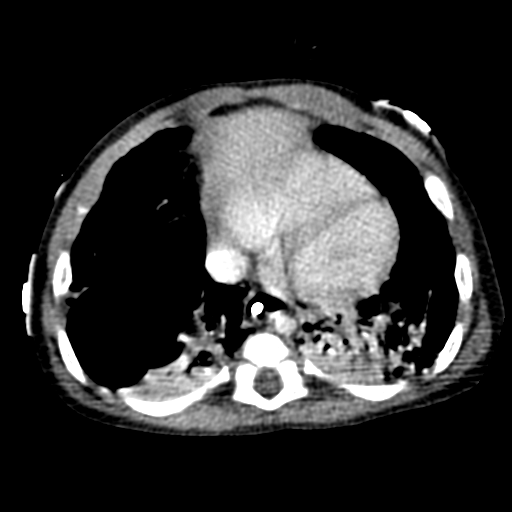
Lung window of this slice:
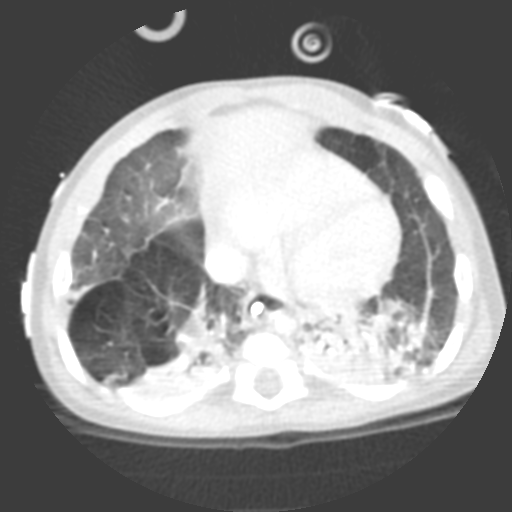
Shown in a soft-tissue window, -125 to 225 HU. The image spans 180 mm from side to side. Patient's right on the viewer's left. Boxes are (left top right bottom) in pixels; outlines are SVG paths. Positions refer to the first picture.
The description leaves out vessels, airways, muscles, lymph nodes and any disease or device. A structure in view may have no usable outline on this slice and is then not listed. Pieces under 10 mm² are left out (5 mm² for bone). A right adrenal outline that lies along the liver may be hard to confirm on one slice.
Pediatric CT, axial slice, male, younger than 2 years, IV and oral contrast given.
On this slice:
- Right lung: outline M179 128L189 135L187 142L178 150L186 159L180 182L192 189L196 204L193 214L203 224L202 266L214 282L242 291L238 312L240 321L230 327L222 314L209 327L205 303L201 300L176 336L180 349L176 357L163 365L149 367L128 385L112 387L97 382L88 374L68 335L70 301L79 295L71 287L72 250L113 166L158 132Z; 33.0 cm²
- Liver: outline M253 106L278 108L309 118L312 121L308 128L310 144L270 153L244 169L232 181L219 211L221 248L211 250L204 213V166L194 149L195 137L205 119Z; 8.7 cm²
- Heart: outline M299 149L329 154L353 168L378 191L394 216L398 247L393 263L378 284L353 299L316 303L268 287L240 270L224 245L222 215L226 197L234 184L260 162L282 152Z; 25.8 cm²
- Esophagus: (244 290 286 323); 1.4 cm²
- Spinal canal: (253 370 281 394)
- Left lung: outline M325 126L364 134L396 149L415 169L427 197L445 224L454 254L456 306L451 329L442 347L431 354L427 363L420 362L422 354L416 351L422 347L426 334L424 318L414 320L398 302L393 301L380 302L373 313L365 309V303L378 296L391 277L400 249V224L389 198L364 173L315 140L316 132Z; 14.5 cm²
- Bones: (53 252 71 295); (58 330 84 381); (78 206 87 214); outline M224 366L227 367L229 374L228 379L221 381L212 387H208L200 398L194 400L180 411L162 416L150 415L134 409L125 400L127 398L134 402L145 403L151 401H164L184 396L190 393L193 389L199 388L206 382H208L211 379L208 375L210 371L213 375H216Z; outline M264 333L277 337L288 350L283 359L295 363L297 373L301 378V385L306 390L304 395L286 401L274 409H264L234 398L237 388V368L244 364L255 365L244 356L246 343L251 337Z with a hole M263 365L275 367L284 383L282 390L271 400H266L252 388L255 372Z; (304 359 324 376); (342 382 404 400); (425 176 452 218); (434 324 462 372); (455 255 472 300)
- Skin surface: outline M266 78H305L338 84L398 108L414 126L433 135L443 147L481 221L503 299L499 333L479 379L467 391L427 407L327 429H287L232 436L165 435L106 425L80 415L66 405L50 386L28 333L30 263L54 197L94 144L143 106L199 84Z